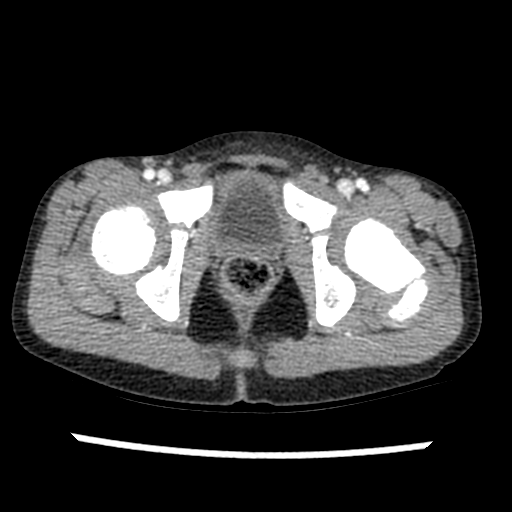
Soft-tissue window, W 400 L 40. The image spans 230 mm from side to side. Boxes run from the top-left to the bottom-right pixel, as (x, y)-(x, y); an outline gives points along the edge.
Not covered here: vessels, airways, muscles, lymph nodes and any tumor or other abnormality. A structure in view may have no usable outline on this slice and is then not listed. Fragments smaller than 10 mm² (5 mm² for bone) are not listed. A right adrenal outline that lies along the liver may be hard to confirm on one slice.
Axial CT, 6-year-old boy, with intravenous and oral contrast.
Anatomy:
The urinary bladder is at outline (235, 170) (262, 172) (273, 179) (287, 232) (285, 244) (278, 252) (264, 254) (224, 250) (212, 244) (210, 231) (220, 204) (224, 177); 10.4 cm². The rectum is at (220, 254)-(274, 306); 4.2 cm². Right femoral head at outline (126, 207) (139, 208) (148, 215) (153, 226) (154, 244) (149, 258) (140, 269) (131, 273) (115, 273) (103, 268) (96, 261) (92, 249) (92, 238) (95, 226) (103, 214); 6.9 cm². The left proximal femur is at outline (369, 218) (387, 227) (425, 270) (395, 292) (384, 291) (352, 271) (346, 262) (345, 247) (351, 229) (358, 222); outline (419, 279) (425, 280) (428, 289) (427, 293) (419, 304) (418, 311) (413, 315) (406, 317) (402, 321) (398, 321) (391, 317) (388, 314) (388, 311) (399, 302) (407, 288) (414, 281); 9.3 cm². The other bones are at outline (173, 229) (182, 230) (188, 236) (184, 246) (182, 269) (179, 276) (179, 315) (176, 319) (168, 321) (153, 311) (137, 294) (135, 283) (142, 276) (158, 266) (163, 269) (167, 265) (171, 253) (171, 231); (158, 185)-(212, 227); outline (289, 182) (306, 193) (327, 202) (336, 208) (328, 227) (312, 232) (304, 221) (296, 219) (287, 211) (284, 205) (283, 188) (284, 185); (312, 235)-(355, 326); (343, 231)-(349, 239). Skin surface: outline (238, 131) (297, 136) (353, 160) (418, 174) (447, 190) (467, 216) (476, 253) (481, 320) (468, 349) (443, 370) (423, 381) (352, 399) (298, 406) (195, 405) (157, 400) (90, 381) (30, 353) (15, 334) (12, 300) (32, 219) (49, 187) (67, 171) (91, 160) (163, 153) (209, 136).